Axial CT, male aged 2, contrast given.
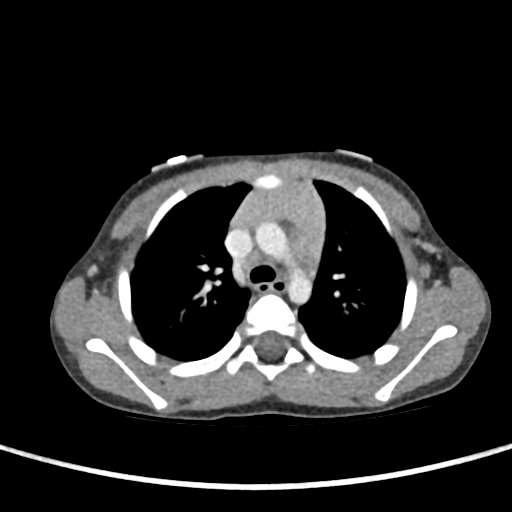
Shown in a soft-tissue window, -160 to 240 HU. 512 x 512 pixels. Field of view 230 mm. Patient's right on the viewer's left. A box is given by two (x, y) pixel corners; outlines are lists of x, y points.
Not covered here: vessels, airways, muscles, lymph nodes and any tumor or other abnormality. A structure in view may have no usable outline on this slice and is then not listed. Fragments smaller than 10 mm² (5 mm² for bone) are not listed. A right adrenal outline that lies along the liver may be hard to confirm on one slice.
Outlined structures:
[{"structure": "right lung", "location": ["outline (236, 184) (244, 184) (248, 190) (227, 223) (222, 243) (231, 259) (231, 277) (240, 289) (248, 292) (243, 315) (227, 341) (210, 355) (199, 359) (178, 359) (162, 353) (148, 343) (134, 317) (131, 280) (138, 257) (176, 205) (202, 190) (228, 188) with a hole (212, 260) (224, 268) (223, 283) (208, 295) (208, 303) (204, 307) (200, 305) (201, 298) (191, 298) (208, 275) (196, 266)"]},
{"structure": "thymus", "location": ["outline (293, 182) (311, 185) (323, 205) (323, 237) (316, 260) (296, 226) (285, 217) (264, 219) (248, 227) (231, 226) (232, 219) (250, 192) (258, 188) (273, 189)"]},
{"structure": "esophagus", "location": ["(255, 280)-(287, 293)"]},
{"structure": "spinal canal", "location": ["(257, 334)-(283, 359)"]},
{"structure": "left lung", "location": ["outline (319, 182) (341, 188) (375, 215) (393, 243) (403, 269) (405, 288) (397, 323) (380, 345) (352, 357) (336, 355) (318, 346) (300, 320) (300, 310) (314, 296) (327, 244) (328, 216) (316, 186) with a hole (334, 271) (343, 271) (346, 278) (335, 282) (331, 278) with a hole (346, 300) (359, 305) (356, 309) (349, 304) (347, 315) (341, 306)"]},
{"structure": "bones", "location": ["outline (95, 338) (103, 341) (110, 350) (150, 391) (164, 400) (166, 403) (165, 406) (157, 408) (149, 396) (111, 357) (104, 353) (88, 349) (86, 343) (89, 340)", "(118, 272)-(131, 320)", "(129, 337)-(155, 364)", "outline (180, 190) (183, 191) (185, 196) (173, 204) (164, 213) (151, 232) (148, 234) (148, 228) (157, 211) (169, 198)", "outline (236, 332) (240, 338) (239, 345) (229, 357) (217, 368) (203, 374) (191, 376) (180, 376) (173, 374) (170, 371) (172, 368) (181, 364) (203, 360) (216, 354) (233, 338)", "outline (248, 345) (251, 346) (257, 358) (256, 363) (258, 365) (282, 366) (286, 363) (285, 357) (290, 348) (295, 349) (302, 356) (302, 359) (299, 361) (289, 363) (285, 368) (278, 372) (271, 379) (269, 379) (251, 361) (247, 360) (243, 361) (234, 373) (230, 373) (227, 369) (228, 363) (237, 359) (245, 347)", "(247, 294)-(294, 335)", "(256, 175)-(279, 187)", "outline (304, 334) (307, 339) (321, 351) (351, 362) (358, 368) (355, 371) (346, 372) (324, 367) (319, 364) (302, 345) (301, 337)", "outline (360, 187) (366, 191) (379, 205) (385, 215) (389, 229) (371, 206) (354, 193)", "(375, 345)-(397, 364)", "outline (445, 325) (453, 326) (456, 329) (456, 332) (452, 336) (441, 339) (430, 346) (410, 370) (394, 385) (389, 397) (385, 400) (378, 399) (376, 397) (377, 392) (399, 375) (422, 350) (435, 332) (440, 327)", "(402, 281)-(416, 328)"]},
{"structure": "skin surface", "location": ["outline (316, 150) (356, 152) (400, 177) (415, 193) (438, 233) (483, 284) (489, 300) (489, 326) (481, 349) (465, 375) (438, 395) (369, 417) (267, 415) (176, 423) (149, 420) (119, 411) (86, 393) (69, 375) (56, 352) (50, 332) (50, 316) (62, 281) (121, 195) (149, 170) (178, 156)"]}]